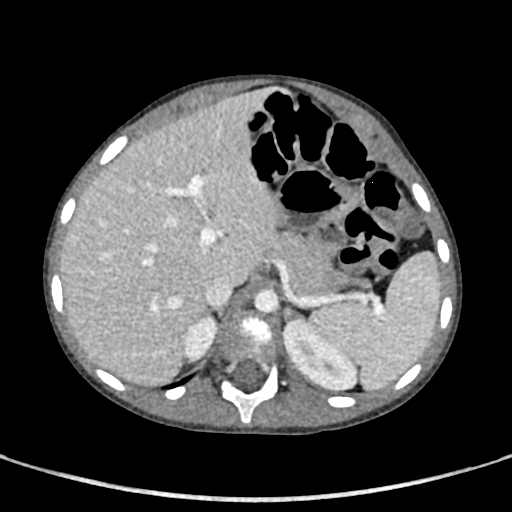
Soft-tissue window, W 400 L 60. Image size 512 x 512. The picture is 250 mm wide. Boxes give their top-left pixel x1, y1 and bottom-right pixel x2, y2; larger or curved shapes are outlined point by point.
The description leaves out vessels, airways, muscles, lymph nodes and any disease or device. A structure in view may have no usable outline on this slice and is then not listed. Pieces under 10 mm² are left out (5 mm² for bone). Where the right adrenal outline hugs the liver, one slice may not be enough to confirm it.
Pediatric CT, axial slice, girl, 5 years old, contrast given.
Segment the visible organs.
- Liver: outline [272, 86, 288, 91, 277, 88, 269, 91, 244, 121, 249, 139, 247, 164, 254, 180, 270, 192, 275, 217, 275, 228, 267, 236, 263, 253, 240, 285, 219, 281, 206, 289, 205, 306, 183, 336, 181, 366, 169, 381, 145, 385, 105, 369, 79, 343, 68, 317, 62, 287, 62, 246, 82, 198, 103, 171, 144, 136, 223, 100]
- Right kidney: outline [205, 316, 213, 317, 216, 322, 216, 330, 213, 339, 202, 357, 195, 361, 189, 361, 184, 353, 184, 339, 186, 333, 196, 321]
- Right adrenal: x1=205 y1=307 x2=223 y2=317
- Vertebral canal: outline [242, 358, 253, 358, 261, 366, 261, 381, 255, 387, 242, 387, 234, 379, 234, 367, 236, 363]
- Large bowel: outline [277, 90, 289, 94, 300, 92, 315, 99, 334, 118, 349, 124, 375, 162, 395, 175, 409, 209, 397, 247, 397, 264, 391, 273, 381, 275, 367, 270, 361, 274, 350, 274, 341, 268, 338, 261, 339, 252, 352, 243, 344, 232, 343, 222, 346, 214, 360, 202, 362, 181, 343, 180, 318, 161, 295, 165, 269, 185, 261, 184, 254, 176, 248, 160, 251, 138, 246, 120, 267, 94]
- Pancreas: outline [280, 231, 293, 232, 301, 236, 307, 242, 310, 251, 315, 256, 329, 263, 330, 267, 323, 273, 314, 294, 299, 295, 292, 290, 284, 262, 268, 244, 270, 235]
- Stomach: outline [302, 167, 317, 168, 349, 186, 358, 195, 356, 203, 339, 215, 309, 230, 286, 227, 281, 223, 274, 209, 274, 197, 284, 179, 292, 171]; outline [329, 270, 334, 270, 348, 276, 359, 276, 362, 279, 362, 282, 360, 284, 351, 285, 334, 292, 320, 293, 318, 291, 320, 283, 325, 273]
- Left adrenal: x1=283 y1=306 x2=305 y2=322
- Left kidney: outline [293, 320, 300, 320, 308, 324, 352, 361, 357, 369, 357, 379, 352, 387, 347, 389, 325, 387, 307, 377, 295, 366, 287, 352, 283, 337, 286, 325]
- Small bowel: outline [335, 219, 341, 220, 341, 229, 346, 239, 346, 243, 337, 251, 332, 259, 327, 260, 315, 254, 311, 250, 307, 234, 322, 224]; outline [412, 208, 417, 212, 422, 219, 425, 228, 421, 236, 418, 238, 408, 239, 404, 237, 402, 233]
- Spleen: outline [424, 251, 432, 253, 439, 273, 439, 307, 432, 333, 423, 351, 403, 372, 381, 387, 366, 390, 360, 382, 358, 365, 321, 334, 311, 324, 309, 316, 323, 306, 342, 303, 359, 303, 367, 306, 374, 315, 384, 314, 386, 293, 394, 274, 409, 258]
- Bone: x1=51 y1=275 x2=62 y2=311; x1=61 y1=199 x2=75 y2=223; x1=97 y1=369 x2=124 y2=390; x1=100 y1=136 x2=126 y2=164; x1=165 y1=386 x2=184 y2=399; outline [273, 367, 275, 367, 276, 370, 277, 389, 271, 397, 262, 400, 253, 408, 248, 422, 242, 421, 238, 407, 232, 401, 226, 399, 223, 396, 223, 382, 228, 382, 244, 394, 252, 394, 254, 392, 259, 391, 263, 387]; outline [249, 318, 257, 318, 258, 320, 264, 322, 267, 325, 267, 328, 270, 332, 270, 337, 266, 341, 258, 342, 254, 339, 255, 337, 253, 335, 244, 331, 242, 325, 243, 320]; x1=328 y1=396 x2=354 y2=407; x1=395 y1=364 x2=420 y2=389; x1=412 y1=184 x2=429 y2=211; x1=437 y1=239 x2=449 y2=262; x1=440 y1=298 x2=451 y2=327
- Body surface (skin): outline [239, 74, 271, 74, 311, 80, 343, 90, 373, 107, 400, 136, 434, 190, 451, 226, 461, 268, 461, 308, 451, 345, 432, 377, 416, 394, 395, 409, 364, 423, 309, 435, 209, 433, 157, 423, 125, 409, 92, 387, 67, 358, 50, 322, 43, 285, 45, 244, 58, 202, 80, 167, 113, 131, 161, 96, 201, 80]